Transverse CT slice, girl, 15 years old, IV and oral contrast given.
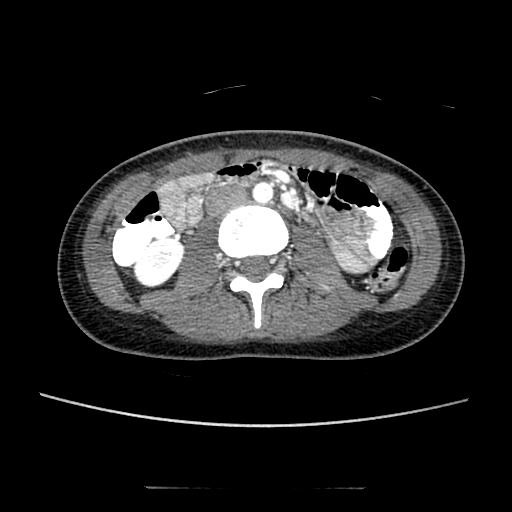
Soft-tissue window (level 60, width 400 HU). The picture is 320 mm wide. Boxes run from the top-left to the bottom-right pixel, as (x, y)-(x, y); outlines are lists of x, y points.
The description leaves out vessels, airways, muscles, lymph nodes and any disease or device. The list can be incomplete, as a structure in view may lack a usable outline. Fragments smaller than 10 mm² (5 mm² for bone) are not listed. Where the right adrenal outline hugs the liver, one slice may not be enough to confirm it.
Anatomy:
[{"structure": "large bowel", "location": ["outline (152, 189) (159, 196) (161, 211) (172, 227) (173, 232) (169, 235) (157, 236) (148, 241) (139, 250) (128, 267) (119, 265) (114, 261) (111, 254) (114, 234) (127, 212)", "outline (398, 234) (409, 245) (411, 256) (409, 265) (401, 281) (392, 291) (386, 293) (375, 292) (368, 287) (368, 276) (383, 263)"], "area": "area 15.6 cm²"},
{"structure": "right kidney", "location": ["(134, 238)-(183, 286)"], "area": "area 6.8 cm²"},
{"structure": "small bowel", "location": ["outline (256, 158) (267, 158) (269, 160) (262, 165) (257, 178) (211, 181) (190, 191) (201, 198) (204, 213) (203, 219) (192, 227) (179, 230) (164, 213) (162, 197) (158, 190) (162, 184) (182, 176) (206, 172) (221, 166)", "outline (278, 164) (311, 166) (350, 174) (377, 194) (389, 216) (392, 233) (385, 253) (373, 267) (361, 272) (345, 271) (340, 267) (314, 219) (314, 198) (296, 177)"], "area": "area 36.8 cm²"},
{"structure": "bone", "location": ["outline (237, 207) (267, 208) (277, 214) (287, 229) (287, 243) (285, 246) (276, 253) (269, 255) (247, 255) (244, 257) (228, 255) (218, 243) (219, 228) (226, 215)", "outline (272, 273) (279, 274) (283, 278) (283, 282) (279, 287) (270, 287) (263, 293) (261, 300) (260, 325) (256, 327) (254, 324) (254, 309) (251, 296) (246, 291) (233, 290) (230, 287) (230, 283) (237, 276) (242, 276) (252, 282) (260, 282)"]},
{"structure": "body surface (skin)", "location": ["outline (228, 130) (299, 130) (341, 138) (393, 158) (427, 182) (447, 205) (457, 223) (465, 259) (459, 293) (442, 321) (408, 347) (364, 359) (161, 359) (115, 351) (89, 337) (66, 309) (57, 276) (60, 241) (78, 202) (103, 175) (137, 154) (181, 138)"]}]